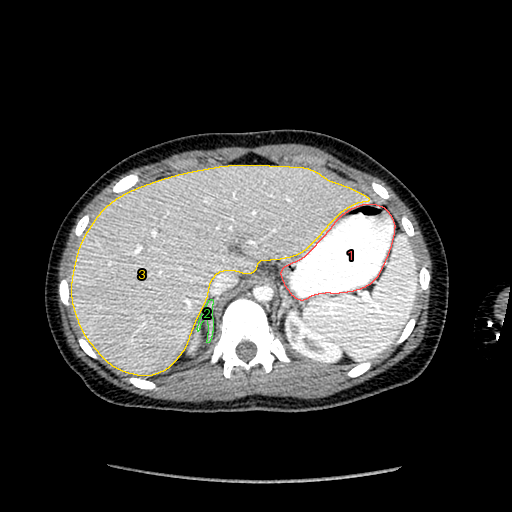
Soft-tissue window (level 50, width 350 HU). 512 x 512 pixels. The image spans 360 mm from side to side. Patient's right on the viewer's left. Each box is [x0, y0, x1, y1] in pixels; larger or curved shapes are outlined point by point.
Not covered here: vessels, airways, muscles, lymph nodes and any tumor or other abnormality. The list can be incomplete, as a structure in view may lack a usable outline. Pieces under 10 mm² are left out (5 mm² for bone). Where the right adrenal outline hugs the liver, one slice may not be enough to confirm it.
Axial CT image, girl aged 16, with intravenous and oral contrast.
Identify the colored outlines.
1: stomach
2: right adrenal gland
3: liver
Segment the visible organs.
The liver is at outline 228,165 308,168 365,195 369,200 342,211 305,250 296,255 261,260 251,273 234,270 217,273 209,284 207,297 184,350 165,370 152,375 137,375 112,366 84,335 72,304 72,275 86,232 107,205 131,190 178,174. The right kidney is at [186, 332, 201, 357]. Right adrenal gland: outline 210,299 213,300 213,331 210,341 206,342 208,332 207,320 205,318 203,320 198,331 196,328 199,318 208,300. Spinal canal at [236, 341, 256, 361]. Left adrenal gland at outline 284,291 295,304 287,304 285,306 278,324 277,314 282,302 281,293. Stomach: outline 362,204 384,207 395,225 391,247 378,276 370,284 353,291 319,293 303,300 295,298 284,285 280,274 282,268 303,257 342,214. Left kidney at outline 292,312 317,334 337,345 342,352 341,357 334,362 323,362 309,358 299,353 291,345 286,335 286,318 288,314. The spleen is at outline 400,233 409,243 416,269 416,288 409,315 398,335 383,351 370,359 357,361 339,344 313,329 303,317 304,308 312,300 326,296 369,296 388,265 395,238. Skeleton: [59, 280, 69, 304]; [75, 216, 88, 235]; [79, 339, 96, 357]; [113, 175, 137, 192]; [129, 377, 154, 389]; outline 238,299 251,300 262,308 270,332 284,348 285,355 289,360 287,362 281,361 271,351 273,361 272,368 268,372 261,363 257,363 248,369 243,366 234,366 230,376 226,377 223,374 225,361 222,357 220,355 216,361 212,361 214,347 222,332 220,327 224,313 228,306 with a hole 243,338 252,341 257,347 255,356 247,365 236,355 235,351 235,347; outline 365,361 369,362 370,364 367,370 355,377 351,377 348,375 352,368; [372, 183, 389, 199]; [398, 319, 415, 342]; [401, 217, 414, 236]; [419, 267, 430, 289]. Outer skin contour at outline 264,130 307,130 347,142 392,173 423,206 443,246 449,285 443,330 429,363 418,376 403,385 351,403 314,411 194,413 128,407 102,399 88,388 63,358 46,314 44,289 48,261 64,218 98,178 140,150 193,134; [474, 285, 510, 352].